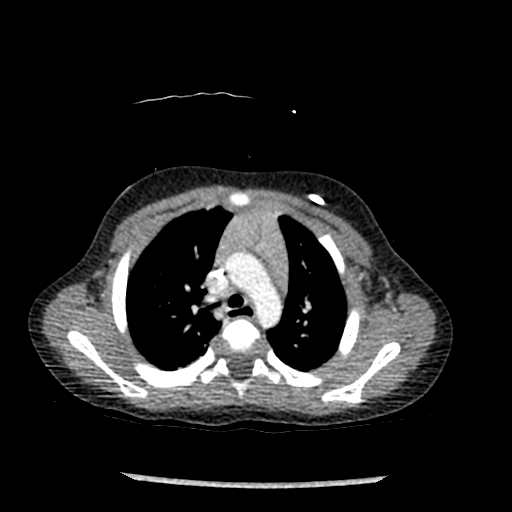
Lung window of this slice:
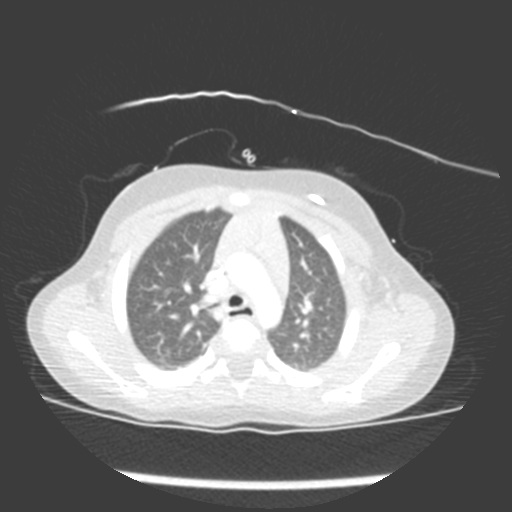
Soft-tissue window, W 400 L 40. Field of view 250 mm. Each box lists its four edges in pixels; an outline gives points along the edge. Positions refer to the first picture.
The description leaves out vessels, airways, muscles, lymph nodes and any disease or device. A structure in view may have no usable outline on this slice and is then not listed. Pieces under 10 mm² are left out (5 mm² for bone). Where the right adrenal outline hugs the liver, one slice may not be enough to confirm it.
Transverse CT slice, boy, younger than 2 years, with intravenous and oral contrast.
Structures:
The right lung is at outline (215, 208) (222, 209) (230, 217) (217, 241) (211, 266) (199, 285) (203, 293) (189, 309) (194, 317) (206, 312) (219, 327) (203, 344) (202, 353) (187, 363) (168, 368) (157, 365) (139, 350) (132, 337) (126, 309) (128, 282) (141, 255) (170, 223) (191, 212) (208, 212). Thymus at outline (244, 209) (263, 210) (273, 215) (277, 221) (287, 255) (287, 283) (284, 295) (278, 289) (263, 258) (254, 251) (245, 248) (235, 249) (227, 253) (218, 263) (213, 264) (224, 230) (231, 219). Esophagus at left=225, top=304, right=255, bottom=319. Spinal canal at left=227, top=353, right=252, bottom=377. Left lung at outline (282, 216) (289, 216) (305, 226) (327, 251) (346, 297) (346, 317) (336, 350) (325, 362) (308, 370) (283, 362) (267, 339) (268, 330) (281, 317) (288, 291) (288, 255) (279, 223). The skeleton is at outline (71, 331) (77, 331) (85, 336) (97, 352) (100, 359) (123, 380) (130, 382) (133, 385) (145, 390) (145, 396) (142, 397) (136, 395) (126, 395) (120, 389) (120, 385) (108, 373) (70, 342) (68, 334); left=112, top=253, right=128, bottom=331; outline (209, 348) (213, 352) (213, 360) (200, 373) (212, 371) (220, 359) (225, 361) (225, 366) (228, 372) (226, 374) (218, 372) (206, 383) (202, 381) (202, 377) (198, 374) (188, 385) (156, 387) (141, 377) (136, 369) (138, 364) (146, 365) (166, 372) (183, 369) (196, 362) (207, 352); left=222, top=319, right=259, bottom=349; left=231, top=194, right=248, bottom=204; left=253, top=359, right=279, bottom=383; outline (270, 350) (286, 366) (298, 372) (310, 374) (314, 377) (319, 378) (320, 382) (316, 385) (308, 387) (295, 386) (288, 383) (286, 378) (268, 361) (268, 352); left=319, top=235, right=344, bottom=272; outline (391, 342) (395, 342) (399, 345) (398, 353) (385, 365) (378, 369) (363, 384) (360, 392) (360, 401) (349, 402) (337, 399) (324, 401) (322, 399) (322, 396) (327, 392) (352, 384) (360, 378) (371, 366) (379, 351) (386, 344); outline (353, 311) (356, 312) (359, 317) (358, 330) (355, 341) (350, 350) (346, 354) (343, 354) (340, 350) (340, 342) (347, 321). Outer skin contour: outline (176, 166) (306, 171) (333, 178) (354, 191) (367, 205) (394, 249) (431, 287) (448, 312) (451, 345) (445, 364) (431, 387) (415, 402) (394, 413) (323, 427) (271, 423) (207, 426) (141, 419) (87, 403) (63, 387) (41, 360) (30, 336) (29, 315) (35, 300) (82, 256) (104, 215) (126, 188) (152, 172).